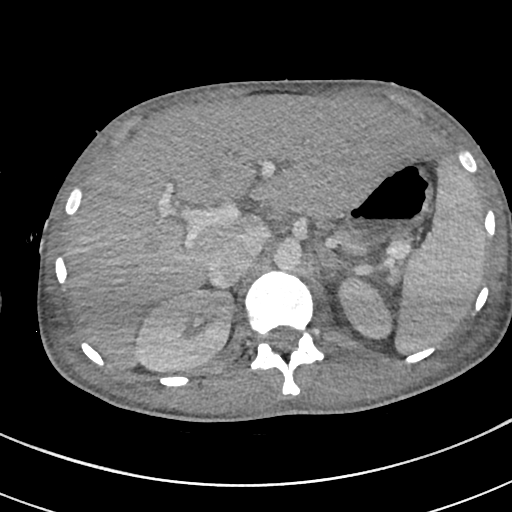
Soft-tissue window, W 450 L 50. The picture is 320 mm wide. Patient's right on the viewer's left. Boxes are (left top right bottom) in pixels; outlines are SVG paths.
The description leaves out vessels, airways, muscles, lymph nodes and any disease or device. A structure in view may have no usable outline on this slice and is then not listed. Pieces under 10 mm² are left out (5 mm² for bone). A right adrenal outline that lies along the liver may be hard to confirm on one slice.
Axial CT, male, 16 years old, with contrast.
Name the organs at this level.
Liver, right kidney, spinal canal, left adrenal gland, left kidney, stomach, pancreas and spleen.
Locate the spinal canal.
At (271 326 296 349).
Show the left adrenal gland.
Outline M314 238L337 256L340 263V267H327L321 263L313 246Z.
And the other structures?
- Liver: outline M266 95L382 98L440 135L454 149L447 155L394 163L374 179L344 213L332 218L321 219L284 211L246 195L237 197L235 206L256 215L270 231L268 241L250 269L227 287L207 281L196 289L170 295L153 305L141 320L135 336L134 366L125 371L117 369L85 337L71 299L70 250L78 207L87 186L114 152L158 112L192 104Z
- Right kidney: outline M203 289L224 291L233 300L229 331L222 347L210 359L191 369L158 371L143 365L135 355V346L147 314L168 298Z
- Left kidney: (338 276 392 339)
- Stomach: outline M405 163L419 164L433 183L431 199L421 223L405 233L382 240H366L356 236L346 219L350 208L378 178Z
- Pancreas: (387 265 403 285)
- Spleen: outline M444 159L458 164L477 190L484 224L483 271L471 304L454 329L438 342L405 354L395 348L404 271L408 260L432 229L438 194V166Z
- Skeleton: (55 258 66 282); (66 189 81 214); (82 343 103 365); (160 376 187 386); outline M271 271L295 276L307 288L311 296L312 311L311 317L303 329H297L290 325H277L261 334L252 327L245 302L246 296L252 284L262 275Z; outline M304 333H307L311 337L312 343L323 355V357L320 360L316 359L311 363H301L297 365L292 371V378L294 383L299 388V392L295 395L291 393L284 394L282 392L284 375L278 368L271 367L267 369H252L251 364L258 354V346L261 343H266L270 347L271 351L277 354L288 365L290 362V357L298 348V342Z; (406 348 433 362); (459 152 476 171); (476 288 487 309); (485 211 494 234)
- Outer skin contour: outline M330 79L380 80L423 94L468 132L490 163L510 201L511 210V322L510 329L495 348L481 362L451 381L404 401L357 413L281 415L219 423L177 421L116 407L67 380L49 359L40 335L37 311L39 239L62 181L93 138L133 106L186 88L248 80Z